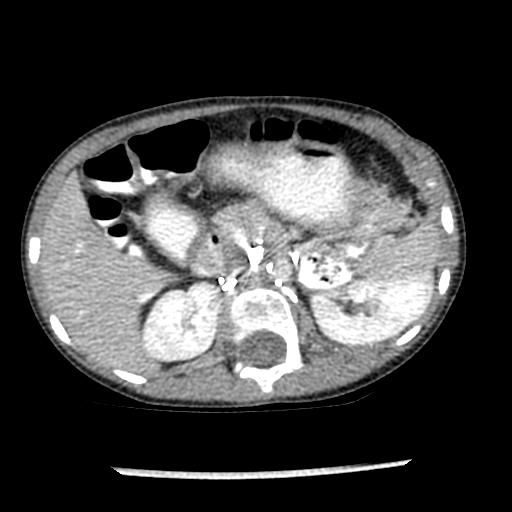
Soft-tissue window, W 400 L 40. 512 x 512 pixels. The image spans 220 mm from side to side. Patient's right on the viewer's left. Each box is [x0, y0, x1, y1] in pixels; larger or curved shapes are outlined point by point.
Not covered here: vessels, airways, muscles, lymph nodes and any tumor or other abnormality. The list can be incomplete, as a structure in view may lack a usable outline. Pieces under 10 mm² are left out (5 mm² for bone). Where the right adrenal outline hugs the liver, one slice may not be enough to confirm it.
Axial CT image, 4-year-old boy, with intravenous and oral contrast.
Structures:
Liver at outline 74,170 79,172 85,208 113,248 130,262 171,276 139,305 137,311 141,348 158,366 159,372 145,375 90,357 75,344 50,304 41,270 43,232 50,208; 24.8 cm². Large intestine at outline 256,104 279,104 321,114 383,138 396,150 423,189 429,202 429,216 407,230 416,206 414,201 397,189 355,173 350,154 336,145 310,140 234,139 209,146 201,157 199,171 174,177 146,194 142,206 141,235 149,260 140,261 124,255 92,216 82,190 82,163 90,156 152,128; outline 362,231 377,232 378,235 360,256 350,261 349,267 353,275 351,281 327,288 315,288 303,284 298,279 298,267 302,257 294,249 294,246 331,234; 37.9 cm². Right kidney: outline 197,282 213,284 222,291 211,343 201,354 189,359 162,360 151,357 144,349 142,330 152,307 166,293 185,293; 8.8 cm². Stomach at outline 187,177 189,179 171,198 175,204 194,213 204,222 204,234 187,266 183,267 155,247 144,228 143,219 146,201 150,195 163,190 178,178; outline 244,142 316,144 343,152 349,162 350,221 331,230 299,225 278,217 266,200 254,191 234,185 212,186 202,170 207,153 221,144; 23.4 cm². Duodenum at [191, 231, 226, 276]; 2.2 cm². The pancreas is at outline 254,200 276,221 296,229 299,232 298,236 295,239 274,243 263,238 241,242 227,234 214,230 211,220 215,215 225,210 248,204; [351, 176, 413, 231]; 8.5 cm². Spinal canal at [245, 332, 286, 364]. Left kidney: outline 431,270 432,289 425,309 387,337 358,344 341,343 327,337 316,320 311,304 315,294 360,281 396,278; 11.4 cm². The bones are at [29, 237, 40, 263]; [50, 315, 69, 343]; [114, 369, 145, 384]; outline 256,288 270,290 283,297 288,304 296,329 299,360 302,365 282,374 271,384 271,390 267,392 263,391 253,378 243,378 240,376 241,371 236,370 238,363 242,368 253,367 268,370 282,364 286,358 286,341 281,335 270,329 264,327 253,329 242,338 238,340 235,338 241,329 232,318 232,302 243,292; [396, 326, 419, 345]; [438, 269, 449, 293]; [441, 207, 453, 232]. Skin surface: outline 273,95 328,98 372,108 427,144 439,156 459,198 466,239 463,275 443,320 427,342 398,368 366,387 326,400 205,411 143,403 97,383 71,364 51,342 38,322 26,292 21,264 22,228 30,198 40,178 68,146 115,118 199,98.